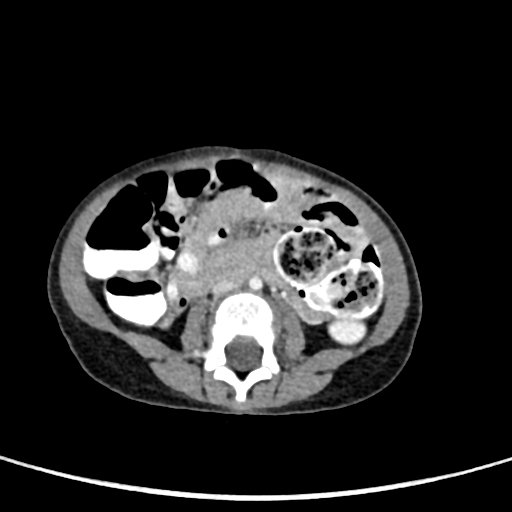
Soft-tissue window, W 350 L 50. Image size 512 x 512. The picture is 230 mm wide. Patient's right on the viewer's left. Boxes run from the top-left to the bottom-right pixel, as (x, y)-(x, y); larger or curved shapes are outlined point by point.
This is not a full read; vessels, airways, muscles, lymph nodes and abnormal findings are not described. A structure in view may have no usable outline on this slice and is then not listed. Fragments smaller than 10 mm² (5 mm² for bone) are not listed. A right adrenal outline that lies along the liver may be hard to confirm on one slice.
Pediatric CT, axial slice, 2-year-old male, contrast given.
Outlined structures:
- Small intestine: outline (224, 157) (252, 160) (271, 170) (321, 186) (338, 196) (362, 221) (370, 238) (356, 244) (333, 227) (314, 221) (300, 221) (287, 228) (272, 246) (273, 266) (290, 290) (303, 304) (326, 314) (327, 318) (317, 323) (307, 322) (280, 288) (252, 275) (242, 286) (229, 279) (216, 282) (203, 295) (193, 297) (166, 328) (161, 327) (169, 300) (159, 270) (161, 243) (151, 225) (154, 204) (132, 178) (153, 168) (208, 163)
- Large intestine: outline (126, 182) (136, 185) (151, 201) (149, 225) (159, 242) (157, 268) (167, 309) (151, 326) (133, 323) (114, 313) (104, 297) (102, 282) (90, 276) (83, 263) (82, 245) (88, 226) (106, 200); outline (301, 223) (330, 228) (355, 247) (370, 240) (375, 244) (383, 261) (383, 296) (373, 313) (362, 318) (339, 317) (307, 305) (296, 295) (276, 268) (273, 251) (277, 241)
- Left kidney: outline (334, 320) (361, 321) (364, 323) (366, 327) (366, 332) (363, 338) (355, 344) (342, 344) (331, 337) (328, 333) (327, 326) (330, 322)
- Skeleton: outline (237, 294) (255, 295) (269, 307) (273, 335) (271, 350) (278, 368) (268, 378) (254, 382) (247, 389) (242, 400) (236, 397) (236, 390) (231, 384) (216, 378) (214, 373) (205, 366) (206, 354) (212, 347) (217, 311) (227, 298) with a hole (237, 334) (253, 336) (264, 350) (261, 366) (242, 381) (225, 366) (223, 351) (225, 345)
- Outer skin contour: outline (204, 145) (267, 148) (307, 160) (362, 189) (394, 221) (408, 245) (417, 271) (421, 316) (407, 361) (383, 389) (362, 401) (336, 409) (283, 415) (230, 415) (136, 401) (99, 383) (80, 365) (58, 325) (47, 289) (48, 265) (63, 224) (77, 204) (113, 174) (165, 152)